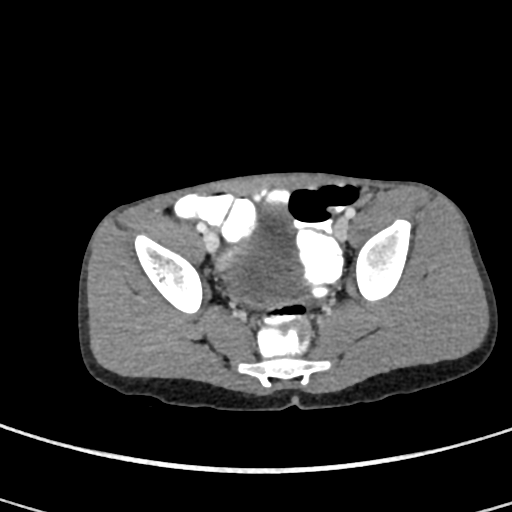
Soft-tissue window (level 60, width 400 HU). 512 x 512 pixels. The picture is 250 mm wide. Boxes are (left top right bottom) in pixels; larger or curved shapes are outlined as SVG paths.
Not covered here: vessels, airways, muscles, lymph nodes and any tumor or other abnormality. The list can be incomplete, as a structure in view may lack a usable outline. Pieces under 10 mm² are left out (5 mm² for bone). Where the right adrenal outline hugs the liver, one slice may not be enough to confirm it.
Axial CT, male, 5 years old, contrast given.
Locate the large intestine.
Outline M334 182L359 184L363 187V195L357 203L344 208L333 221L332 234L344 252L343 271L334 289L324 299L317 300L312 297V289L304 276L305 268L296 243L297 230L288 211V196L297 188Z.
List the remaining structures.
- Small intestine: outline M269 186H280L290 191L287 195V208L278 202H259L255 207V228L240 256L218 271L215 257L226 245L222 234L201 220L179 218L174 213L175 201L193 192L205 194L229 191L238 196H249Z
- Urinary bladder: outline M260 203L279 204L289 215L296 231L294 243L303 267V278L311 292L309 299L252 306L236 301L226 292L221 280L222 272L242 255L257 227V205Z
- Rectum: outline M298 301L306 302L309 307L308 316L312 336L306 353L302 356H280L263 359L260 356L256 341V333L261 327V313L277 304Z
- Bones: outline M139 235H144L179 255L196 271L202 289L201 302L196 311L187 313L178 309L153 284L142 267L136 252L135 239Z; outline M281 358H290L307 362L327 361L330 365L326 369L313 371L308 376V381L305 384L301 382L304 377L302 374L288 378L269 375L267 380L270 385L268 387L264 386L256 376L238 370L240 364H259L265 361Z; outline M398 219L405 220L410 224L408 248L401 274L394 288L386 296L376 300H368L362 295L357 283L356 263L358 255L370 238Z
- Skin surface: outline M260 172H309L350 179L405 180L424 184L444 194L467 219L493 289L497 333L487 358L470 373L434 387L329 409L222 411L182 407L122 393L99 381L86 366L80 349L78 284L86 247L100 221L115 208L140 198L220 178Z